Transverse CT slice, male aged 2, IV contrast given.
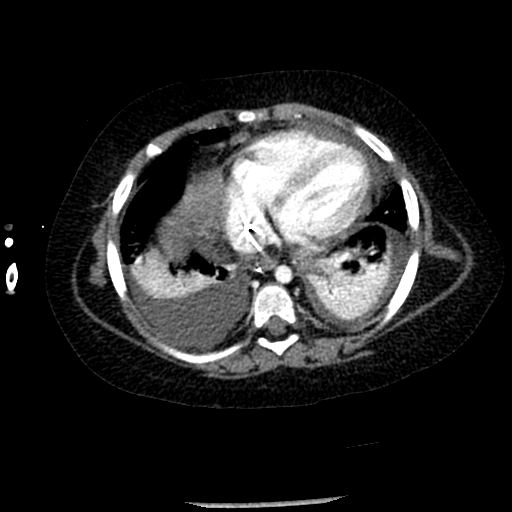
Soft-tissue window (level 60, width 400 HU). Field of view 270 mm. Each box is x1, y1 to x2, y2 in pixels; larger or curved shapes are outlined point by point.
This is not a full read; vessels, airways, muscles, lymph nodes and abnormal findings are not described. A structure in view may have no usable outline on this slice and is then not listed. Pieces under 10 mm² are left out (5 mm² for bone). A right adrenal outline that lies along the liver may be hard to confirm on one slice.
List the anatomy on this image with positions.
Vertebral canal at outline [274, 317, 281, 318, 287, 324, 287, 330, 282, 336, 278, 338, 273, 338, 269, 336, 266, 331, 266, 324, 268, 320]. Right lung: outline [218, 126, 226, 127, 230, 132, 224, 158, 188, 187, 175, 215, 167, 220, 159, 241, 126, 262, 119, 250, 118, 223, 141, 169, 185, 132]; outline [188, 246, 195, 248, 211, 264, 212, 269, 209, 272, 202, 272, 189, 263, 185, 256, 187, 251, 186, 249]. Left lung: outline [395, 186, 398, 186, 401, 190, 406, 213, 406, 223, 403, 229, 397, 229, 392, 227, 376, 219, 373, 216, 373, 211, 376, 206]. Heart at outline [284, 127, 346, 140, 365, 152, 369, 163, 369, 184, 363, 210, 348, 227, 313, 246, 249, 255, 236, 253, 226, 245, 222, 234, 219, 204, 221, 168, 229, 155, 250, 138]. Esophagus: x1=253 y1=259 x2=276 y2=273. Bone at outline [110, 242, 115, 247, 119, 258, 125, 285, 123, 296, 121, 296, 118, 293, 112, 281, 108, 267, 107, 250, 108, 244]; outline [129, 174, 133, 177, 129, 193, 119, 210, 115, 213, 112, 207, 115, 191, 122, 180]; x1=147 y1=144 x2=160 y2=155; outline [235, 346, 238, 347, 231, 353, 204, 362, 188, 361, 176, 356, 169, 351, 172, 350, 175, 352, 192, 356, 205, 356, 223, 352]; x1=239 y1=112 x2=254 y2=120; outline [267, 286, 280, 287, 289, 297, 294, 317, 294, 320, 292, 322, 282, 318, 276, 313, 273, 313, 260, 326, 256, 325, 255, 312, 253, 309, 254, 303, 258, 294]; x1=258 y1=335 x2=297 y2=354; outline [357, 128, 368, 132, 379, 140, 389, 150, 392, 159, 387, 160, 379, 155, 356, 132]; outline [415, 252, 417, 253, 417, 267, 411, 287, 400, 306, 389, 318, 385, 320, 389, 311, 388, 307, 399, 285, 408, 261]; outline [403, 180, 409, 183, 417, 200, 418, 223, 416, 228, 414, 228, 409, 221, 401, 185]. The body surface (skin) is at outline [290, 69, 335, 70, 360, 76, 390, 92, 421, 121, 499, 242, 504, 276, 495, 299, 468, 339, 437, 363, 378, 389, 308, 405, 259, 409, 196, 407, 129, 393, 111, 385, 77, 356, 60, 329, 46, 294, 44, 255, 47, 239, 78, 166, 105, 125, 127, 104, 152, 90, 186, 80].